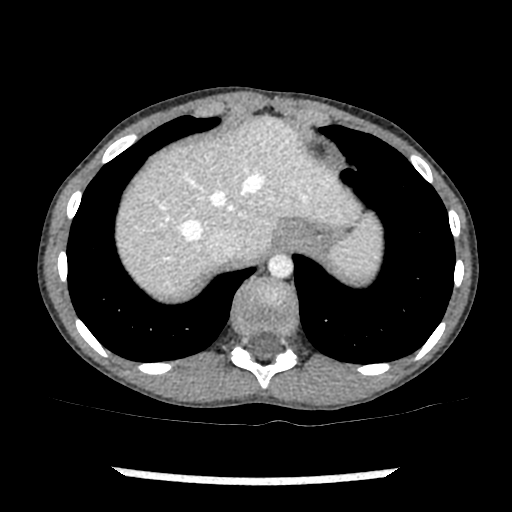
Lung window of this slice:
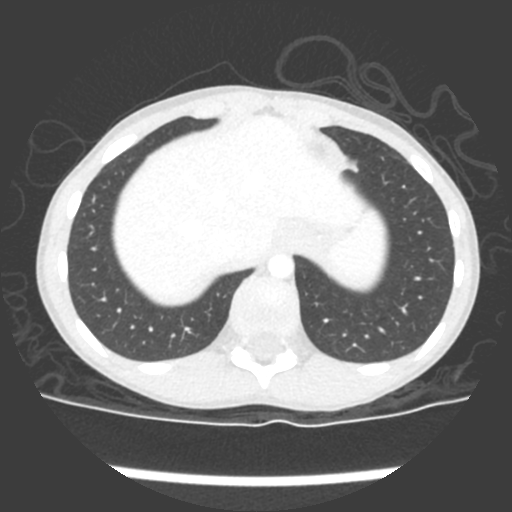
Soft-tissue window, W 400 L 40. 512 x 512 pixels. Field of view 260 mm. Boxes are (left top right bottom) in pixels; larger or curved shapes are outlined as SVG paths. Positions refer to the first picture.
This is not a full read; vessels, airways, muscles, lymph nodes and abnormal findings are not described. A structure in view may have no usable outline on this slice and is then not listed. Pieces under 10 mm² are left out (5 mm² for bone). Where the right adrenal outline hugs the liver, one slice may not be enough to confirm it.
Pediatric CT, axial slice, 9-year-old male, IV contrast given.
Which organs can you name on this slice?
Right lung, liver, spinal canal, esophagus, left lung, heart, stomach and spleen.
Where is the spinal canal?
Outline M262 329L269 330L275 333L280 338L281 341L278 351L271 357H258L254 355L248 348L247 339L249 335L256 330Z.
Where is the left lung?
Outline M326 126H342L370 134L396 150L431 185L447 213L455 254L451 294L443 315L429 336L416 349L396 359L355 363L331 357L308 338L300 320L294 255L314 262L342 286L361 291L369 290L376 283L386 261V226L380 214L343 177L345 172L358 169L322 132Z; 54.0 cm².
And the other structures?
- Right lung: outline M181 116L211 118L217 122L208 129L173 139L150 153L125 184L113 216V245L119 263L139 290L163 306L191 302L222 274L247 268L252 269V273L233 293L227 320L206 347L174 359L137 361L123 357L102 344L78 316L68 288V239L84 192L101 168L153 130Z; 42.7 cm²
- Liver: outline M255 117L275 118L293 129L307 153L329 170L358 202L361 210L357 219L353 224L344 226L302 217H280L272 230L269 249L256 257L240 256L228 231L212 232L205 238V248L215 265L205 269L178 297L153 295L132 277L116 241L118 213L127 188L148 164L162 154L183 146L217 140Z; 63.3 cm²
- Esophagus: outline M283 220H295L303 222L305 225L304 234L299 237H291L283 242H278L274 238V233L279 223Z; 1.4 cm²
- Heart: outline M304 134H312L319 136L331 144L340 153L342 157V162L340 166L337 168H333L317 160L303 145L301 137Z; 2.2 cm²
- Stomach: outline M315 223L333 224L342 228L345 233L337 241L333 243H325L314 238L309 234V226Z; 1.5 cm²
- Spleen: outline M366 212H372L379 221L382 252L375 275L368 283L361 284L336 269L330 262L328 252L334 244L345 238L353 230L361 216Z; 6.7 cm²
- Bones: (57 252 67 280); (66 191 81 218); outline M77 320H79L87 328L99 343L106 353L105 356L97 352L80 335L75 324Z; outline M129 135L135 136L134 140L130 145L108 161H102L105 151L111 144L120 138Z; (139 363 170 374); outline M236 347L245 350L249 354L250 359L262 367L274 364L276 362V358L280 354L284 353L289 349L295 355L296 362L290 368L276 372L269 379L267 385L265 387H262L256 376L250 370L240 367L232 361L231 353Z; (358 364 388 375); (411 155 432 182); outline M441 323H443L445 327L439 339L425 354L419 359H416V356L420 350Z; (449 210 460 236); (454 260 464 285)
- Skin surface: outline M229 86L311 94L373 113L412 138L461 196L471 218L477 249V281L473 300L461 328L443 353L400 386L364 403L328 411L265 404L215 408L173 405L135 391L95 368L72 348L53 321L40 291L37 263L46 215L63 182L112 129L131 115L183 94Z